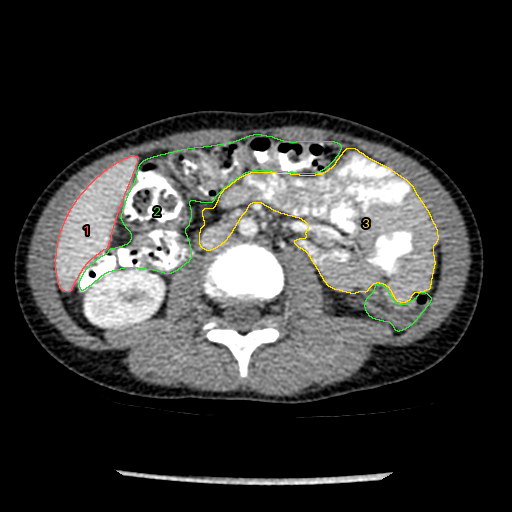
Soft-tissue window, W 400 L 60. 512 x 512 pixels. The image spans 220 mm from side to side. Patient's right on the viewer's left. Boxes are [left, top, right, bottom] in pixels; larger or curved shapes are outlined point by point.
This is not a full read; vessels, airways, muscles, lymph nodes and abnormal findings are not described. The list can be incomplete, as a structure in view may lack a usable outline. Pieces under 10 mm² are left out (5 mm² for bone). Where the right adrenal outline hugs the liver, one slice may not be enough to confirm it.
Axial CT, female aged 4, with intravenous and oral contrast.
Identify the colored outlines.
1: liver
2: large bowel
3: small bowel
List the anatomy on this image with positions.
Liver: outline 131,155 138,157 137,163 119,207 107,248 85,265 70,291 62,290 56,276 55,255 58,236 70,208 97,176
Small bowel: outline 346,148 357,149 406,179 428,210 438,235 433,246 435,264 429,289 415,292 409,300 400,302 387,286 378,282 365,292 355,293 328,286 308,254 294,243 294,240 306,236 307,224 298,217 280,213 260,202 248,206 220,245 210,250 200,246 199,232 204,224 202,210 212,208 223,189 236,179 250,172 321,174
Large bowel: outline 253,134 290,142 334,141 341,145 341,149 328,166 315,173 253,170 231,182 212,202 191,200 191,218 185,229 191,258 177,270 164,273 125,267 109,271 85,289 80,289 79,280 85,269 110,248 126,244 131,238 120,217 143,160 181,149 232,142; outline 377,283 382,284 387,289 391,297 399,304 407,303 415,298 419,292 427,293 431,297 431,300 411,325 405,329 397,331 388,321 372,318 365,310 365,300 373,291 375,284
Right kidney: outline 130,269 151,272 163,280 165,291 157,310 147,319 125,326 105,327 91,323 84,310 88,290 107,275
Bone: outline 244,246 265,248 274,256 277,267 283,274 283,285 279,292 270,298 250,297 251,295 247,293 241,297 232,296 217,287 213,293 220,293 221,295 208,293 206,283 213,288 216,286 208,273 217,257 224,254 229,248; outline 210,323 214,324 211,327 212,329 232,329 241,336 245,336 254,330 262,330 266,328 273,328 278,332 278,336 274,341 262,342 255,347 249,356 247,374 243,377 240,374 238,360 231,350 225,344 213,341 208,338 207,333 210,329 206,328 205,326
Body surface (skin): outline 208,110 301,110 338,116 401,140 432,160 451,178 475,217 482,244 483,273 472,318 460,340 445,357 402,381 310,403 163,400 127,395 93,383 61,364 40,344 18,301 14,262 22,226 42,191 71,162 115,136 170,116